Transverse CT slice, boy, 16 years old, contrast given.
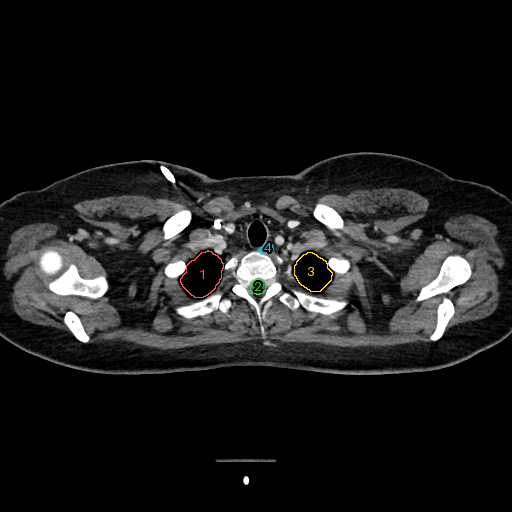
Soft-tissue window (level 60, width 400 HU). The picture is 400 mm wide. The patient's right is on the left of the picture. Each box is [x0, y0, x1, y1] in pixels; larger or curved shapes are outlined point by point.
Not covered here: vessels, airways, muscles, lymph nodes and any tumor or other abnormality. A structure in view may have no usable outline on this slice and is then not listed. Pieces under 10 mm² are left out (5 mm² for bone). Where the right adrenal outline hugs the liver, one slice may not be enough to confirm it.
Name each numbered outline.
1: right lung
2: spinal canal
3: left lung
4: esophagus
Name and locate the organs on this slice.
Right lung: [180, 250, 223, 297]
Spinal canal: [250, 278, 266, 294]
Esophagus: [258, 243, 273, 253]
Left lung: [294, 252, 332, 291]
Skeleton: [41, 252, 61, 272]; outline 72,265 76,268 78,275 82,279 92,280 95,278 102,277 107,285 103,294 98,297 91,297 87,295 73,293 59,294 53,291 50,288 50,285 61,277; outline 68,312 72,312 79,319 88,337 86,341 82,341 77,338 66,324 64,317; [164, 210, 190, 238]; [166, 262, 185, 277]; outline 213,296 218,296 221,302 227,301 229,303 228,307 224,311 218,307 214,307 207,313 193,317 187,317 179,312 179,309 181,308 191,306 204,300 207,300; [226, 259, 235, 267]; outline 255,252 268,257 275,268 275,274 272,277 267,279 256,277 251,280 245,287 248,294 252,298 257,307 244,297 238,295 233,291 233,288 240,282 237,271 241,265 243,258; outline 275,282 280,286 279,291 269,298 264,299 263,298 266,294 266,291; outline 297,293 310,296 319,300 333,300 341,302 343,303 343,306 340,309 331,313 322,313 308,309 301,303 296,307 290,306 280,299 285,294 295,298 297,296; [314, 204, 342, 228]; [329, 258, 349, 273]; outline 451,256 460,257 467,262 470,269 470,274 468,278 464,282 455,285 447,291 437,293 425,299 419,299 418,297 422,289 438,276 443,263 447,258; outline 445,300 449,300 453,305 453,314 441,335 438,338 433,339 432,335 436,329 438,321 438,307
Outer skin contour: outline 353,152 380,152 410,158 452,178 492,188 511,199 510,336 447,367 378,375 324,373 267,365 232,365 170,373 95,373 43,359 0,337 1,202 79,172 120,162 157,160 222,179 291,175 328,158